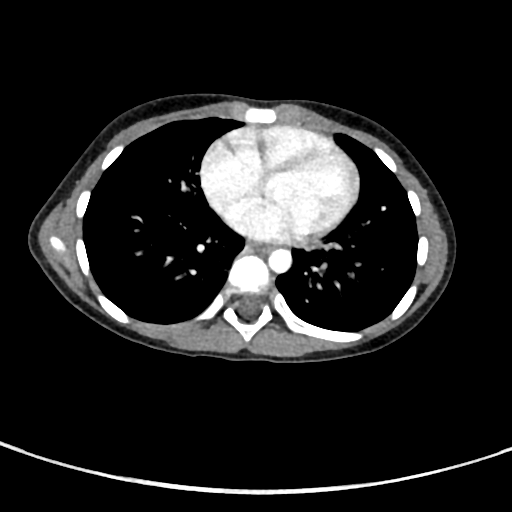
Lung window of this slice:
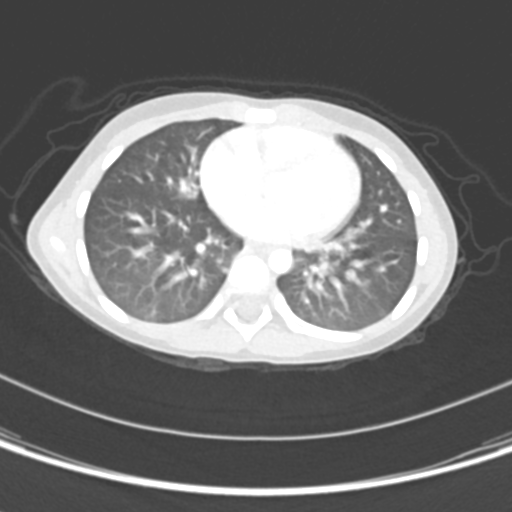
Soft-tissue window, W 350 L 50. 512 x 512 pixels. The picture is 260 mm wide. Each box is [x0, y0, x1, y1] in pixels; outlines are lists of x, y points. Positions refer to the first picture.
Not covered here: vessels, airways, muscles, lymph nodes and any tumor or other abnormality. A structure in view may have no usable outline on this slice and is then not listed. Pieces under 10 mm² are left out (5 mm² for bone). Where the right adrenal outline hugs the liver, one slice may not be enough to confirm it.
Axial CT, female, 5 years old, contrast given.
On this slice:
- Spinal canal: [238, 297, 261, 318]
- Right lung: outline 207,118 232,120 237,125 209,143 196,166 190,166 186,176 179,179 178,190 186,198 194,198 200,192 208,208 243,241 243,246 232,255 229,265 221,269 225,280 198,313 169,323 139,319 117,305 102,290 92,272 84,242 84,215 90,197 103,174 133,142 173,122 with a hole 191,147 196,149 195,166 190,159 with a hole 128,212 140,214 150,231 133,234 130,230 141,225 131,220 with a hole 208,229 220,243 207,245 206,252 200,256 195,245 207,236 with a hole 150,242 154,247 144,258 135,258 131,254 133,249 with a hole 174,251 180,253 184,262 177,260 158,272 163,256 with a hole 194,263 198,270 196,276 189,276 169,287 167,285 175,273; 52.1 cm²
- Left lung: outline 338,136 346,136 370,150 395,177 411,207 417,235 413,276 401,298 382,318 350,331 323,327 303,319 292,310 276,284 278,277 288,273 300,260 293,251 316,252 318,261 302,272 305,285 318,296 327,297 323,284 328,278 343,304 348,306 342,283 330,274 338,263 331,263 329,255 343,256 347,249 357,248 352,240 372,219 369,217 357,227 349,227 343,234 338,234 358,205 362,186 360,169 337,141 with a hole 348,269 356,272 361,286 345,277; 31.7 cm²
- Heart: outline 270,124 294,126 325,137 347,155 356,169 358,189 355,200 344,217 320,237 301,242 274,243 245,236 231,228 206,198 201,166 213,143 236,129; 38.3 cm²
- Esophagus: [251, 243, 271, 251]
- Bones: [51, 237, 63, 249]; [76, 191, 89, 216]; [76, 240, 88, 274]; [99, 296, 127, 322]; [102, 146, 121, 168]; [199, 295, 223, 318]; outline 265,306 269,308 271,318 261,326 247,341 224,316 224,312 228,308 231,308 237,320 241,324 252,325 257,322; [229, 256, 268, 291]; [246, 108, 275, 123]; outline 278,294 282,296 291,312 304,322 326,330 359,334 360,337 351,341 338,342 294,331 289,327 285,319 275,307 274,300; [376, 148, 396, 171]; [392, 286, 415, 319]; [408, 191, 420, 215]; [417, 237, 428, 264]
- Skin surface: outline 180,94 317,101 365,116 393,134 434,184 447,208 455,235 455,259 449,280 428,313 407,333 374,351 325,361 281,363 190,356 148,347 101,326 67,301 45,275 30,250 29,231 35,216 88,145 113,119 145,102